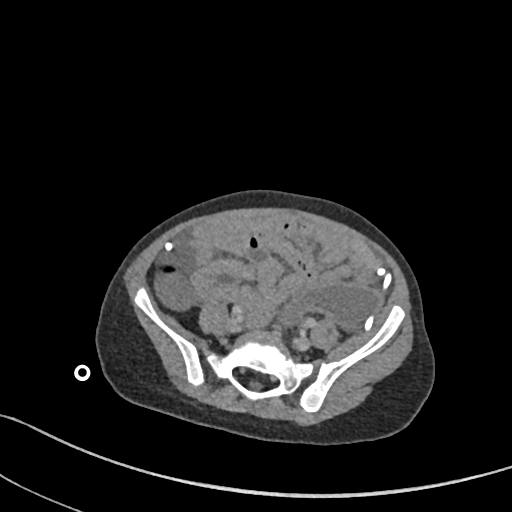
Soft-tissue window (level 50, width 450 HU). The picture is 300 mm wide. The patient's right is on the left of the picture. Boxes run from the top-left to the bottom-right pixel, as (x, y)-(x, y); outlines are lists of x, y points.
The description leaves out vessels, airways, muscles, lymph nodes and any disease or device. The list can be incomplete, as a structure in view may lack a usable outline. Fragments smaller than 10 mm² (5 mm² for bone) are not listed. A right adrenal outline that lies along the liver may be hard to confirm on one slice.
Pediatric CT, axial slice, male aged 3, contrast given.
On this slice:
| Structure | Location |
|---|---|
| Large intestine | (153, 263)-(192, 312); outline (328, 282) (354, 282) (371, 286) (383, 294) (384, 303) (356, 332) (344, 331) (318, 311) (306, 311) (292, 328) (287, 328) (277, 321) (278, 310) (296, 292) (310, 285); 17.8 cm² |
| Small intestine | outline (286, 212) (299, 214) (323, 228) (375, 249) (384, 259) (375, 271) (383, 278) (381, 289) (354, 280) (309, 283) (294, 291) (267, 324) (247, 329) (238, 305) (209, 300) (195, 306) (188, 272) (174, 261) (154, 262) (161, 251) (172, 250) (175, 236) (207, 218); 51.5 cm² |
| Bones | outline (140, 289) (143, 289) (145, 291) (153, 310) (160, 320) (169, 329) (194, 346) (203, 377) (200, 383) (194, 384) (188, 379) (186, 363) (182, 351) (175, 340) (136, 303) (135, 297); outline (248, 343) (273, 346) (295, 364) (309, 364) (311, 371) (300, 380) (294, 389) (287, 393) (253, 399) (241, 391) (228, 378) (218, 375) (208, 359) (212, 355) (219, 361) with a hole (238, 365) (245, 365) (273, 374) (280, 380) (280, 384) (276, 388) (263, 393) (249, 391) (236, 382) (231, 375) (232, 369); outline (395, 306) (398, 306) (403, 311) (403, 317) (391, 336) (378, 348) (346, 368) (332, 382) (318, 409) (315, 411) (307, 411) (301, 405) (300, 400) (305, 390) (317, 379) (322, 365) (339, 361) (364, 346) (379, 331) |
| Skin surface | outline (244, 190) (290, 192) (345, 206) (373, 224) (408, 263) (421, 296) (425, 328) (434, 358) (434, 377) (423, 405) (398, 432) (375, 441) (345, 445) (257, 441) (136, 405) (117, 393) (104, 377) (96, 351) (96, 327) (108, 286) (124, 258) (148, 232) (171, 216) (206, 200) |